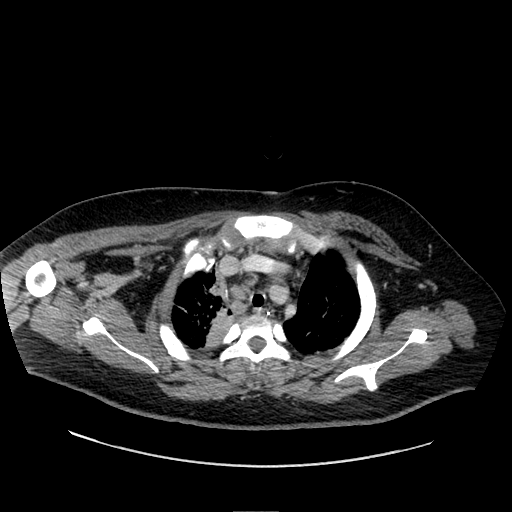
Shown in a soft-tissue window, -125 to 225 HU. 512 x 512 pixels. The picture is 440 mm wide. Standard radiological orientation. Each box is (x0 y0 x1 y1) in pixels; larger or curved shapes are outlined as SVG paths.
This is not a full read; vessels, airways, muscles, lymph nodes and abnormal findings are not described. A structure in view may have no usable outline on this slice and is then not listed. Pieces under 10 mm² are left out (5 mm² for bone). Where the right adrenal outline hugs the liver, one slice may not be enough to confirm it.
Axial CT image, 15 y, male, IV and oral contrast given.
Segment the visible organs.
[{"structure": "right lung", "location": ["(172 272 220 347)"]},
{"structure": "spinal canal", "location": ["(248 336 264 350)"]},
{"structure": "esophagus", "location": ["(255 306 274 316)"]},
{"structure": "left lung", "location": ["outline M329 250L341 257L355 285L359 313L351 330L337 345L303 353L287 338L284 323L296 313L298 294L313 257L317 254L324 255Z"]},
{"structure": "bones", "location": ["(25 260 56 296)", "outline M92 317L97 318L101 322L105 330L117 343L126 349L148 359L157 368V371H155L141 359L129 354L122 349L104 333H86L83 328V324L85 321Z", "outline M162 326H166L171 330L184 349L188 358L187 359H179L168 352L160 335V328Z", "(185 256 202 273)", "outline M265 321L272 329L276 324L281 327L285 339L281 341L275 335L273 336V339L287 352L289 357L287 359L273 356L265 357L257 362L245 356L229 357L223 360L220 359L222 353L236 343L240 338L238 335L229 342L224 341L229 329L234 324L238 325L241 333L249 326H265Z with a hole M255 334L260 335L267 342L265 347L258 354H255L246 343V341Z", "(224 241 228 245)", "(235 216 291 238)", "(289 245 293 251)", "outline M359 264L366 273L373 288L375 296V309L373 318L367 331L359 342L344 355L335 358L356 327L360 318L362 304L357 283V266Z", "outline M414 329H421L426 333L427 337L424 342L408 343L399 353L390 357L381 364L374 374V380L376 385L375 388L369 389L366 385L365 380L359 375H349L338 381H335L340 374L351 367L373 363L392 356L405 344Z"]},
{"structure": "skin surface", "location": ["outline M334 180L377 186L406 201L498 296L503 306L501 326L483 372L472 388L383 423L242 431L237 428L200 427L129 413L38 377L27 369L16 345L1 293L0 249L54 213L82 200L140 188L188 186L288 190Z"]}]